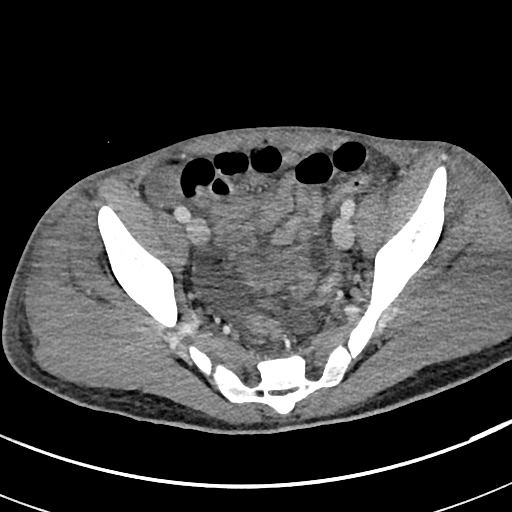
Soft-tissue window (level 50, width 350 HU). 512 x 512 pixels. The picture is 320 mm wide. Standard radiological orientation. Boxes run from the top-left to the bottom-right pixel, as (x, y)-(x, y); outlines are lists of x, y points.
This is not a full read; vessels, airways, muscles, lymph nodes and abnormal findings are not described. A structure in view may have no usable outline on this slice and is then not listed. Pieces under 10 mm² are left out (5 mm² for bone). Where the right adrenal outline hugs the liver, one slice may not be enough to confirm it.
Axial CT, 16 y, male, contrast given.
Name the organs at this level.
Large intestine, small intestine and rectum.
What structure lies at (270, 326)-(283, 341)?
Rectum.
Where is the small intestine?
Outline (348, 139) (362, 142) (368, 155) (359, 171) (336, 172) (329, 183) (321, 187) (328, 262) (317, 284) (296, 301) (285, 289) (264, 296) (253, 295) (238, 279) (228, 256) (213, 242) (208, 216) (179, 197) (176, 179) (182, 164) (191, 157) (212, 157) (221, 151) (248, 151) (255, 146) (271, 144) (282, 150) (293, 150) (301, 157) (316, 150) (331, 153); 70.7 cm².
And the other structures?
Large intestine: (163, 157)-(182, 166); (246, 313)-(278, 337); (256, 298)-(272, 309); outline (337, 255) (342, 255) (345, 259) (345, 272) (341, 285) (335, 295) (327, 303) (314, 310) (299, 311) (294, 309) (294, 304) (307, 297) (316, 289) (325, 270) (334, 257); outline (364, 172) (369, 175) (371, 180) (370, 185) (362, 191) (345, 198) (335, 209) (330, 213) (327, 213) (325, 208) (325, 198) (327, 194) (342, 180) (354, 174); 11.8 cm²
Bones: outline (103, 206) (111, 208) (130, 235) (170, 271) (177, 311) (174, 325) (165, 326) (155, 319) (129, 296) (115, 276) (98, 225) (98, 213); outline (191, 347) (194, 347) (208, 358) (211, 365) (209, 373) (202, 370) (192, 359) (190, 355); outline (439, 167) (445, 169) (446, 193) (437, 241) (427, 259) (381, 312) (365, 345) (355, 357) (350, 357) (339, 381) (315, 389) (286, 413) (280, 413) (263, 402) (233, 402) (224, 395) (214, 377) (218, 366) (229, 370) (251, 389) (262, 381) (258, 369) (260, 362) (299, 356) (305, 363) (304, 377) (316, 382) (323, 375) (330, 355) (338, 347) (350, 352) (350, 334) (371, 301) (376, 254) (409, 221) with a hole (294, 386) (299, 388) (284, 396) (271, 396) (267, 392)
Skin surface: outline (258, 126) (322, 126) (383, 138) (438, 140) (459, 146) (479, 159) (511, 195) (510, 363) (386, 413) (344, 423) (250, 436) (204, 433) (87, 409) (23, 377) (1, 351) (1, 307) (24, 247) (52, 204) (77, 182) (100, 170) (194, 136)